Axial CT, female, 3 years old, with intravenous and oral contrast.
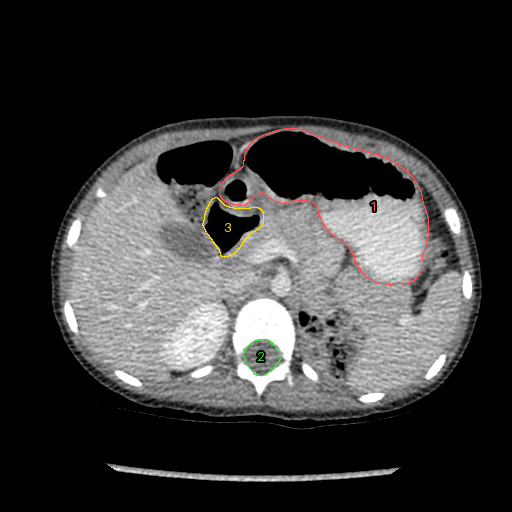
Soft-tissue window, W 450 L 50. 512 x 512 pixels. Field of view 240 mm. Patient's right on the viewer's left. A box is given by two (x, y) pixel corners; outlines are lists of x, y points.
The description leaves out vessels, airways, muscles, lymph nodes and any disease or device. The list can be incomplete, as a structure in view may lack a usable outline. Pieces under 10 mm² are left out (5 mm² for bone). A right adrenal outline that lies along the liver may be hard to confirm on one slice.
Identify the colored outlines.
1: stomach
2: spinal canal
3: duodenum
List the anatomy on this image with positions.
[{"structure": "liver", "location": ["outline (153, 154) (153, 173) (185, 222) (162, 223) (157, 233) (160, 246) (192, 263) (229, 270) (216, 295) (191, 307) (167, 335) (161, 349) (161, 360) (169, 378) (163, 381) (148, 381) (104, 364) (82, 334) (69, 296) (74, 251) (88, 213) (122, 174)"]},
{"structure": "large intestine", "location": ["outline (216, 137) (227, 137) (231, 140) (235, 149) (235, 163) (216, 182) (217, 190) (208, 199) (200, 223) (196, 224) (188, 219) (158, 176) (156, 159) (160, 152) (168, 148)", "outline (340, 306) (354, 322) (363, 327) (361, 350) (345, 372) (341, 385) (324, 376) (315, 366) (298, 356) (294, 319) (294, 313) (297, 310) (332, 313)", "outline (432, 238) (438, 238) (445, 244) (452, 259) (452, 263) (437, 275) (432, 275) (426, 272) (426, 263) (430, 240)"]},
{"structure": "gallbladder", "location": ["outline (167, 224) (185, 224) (198, 230) (214, 247) (217, 253) (216, 258) (210, 262) (193, 260) (170, 251) (164, 247) (160, 240) (160, 230) (162, 226)"]},
{"structure": "right kidney", "location": ["outline (216, 299) (224, 304) (228, 314) (226, 336) (218, 352) (208, 361) (189, 369) (170, 369) (162, 355) (166, 341) (173, 329) (191, 310)"]},
{"structure": "duodenum", "location": ["outline (214, 197) (217, 197) (225, 205) (230, 207) (258, 207) (263, 212) (262, 225) (245, 239) (236, 252) (224, 257) (220, 255) (219, 250) (202, 225) (206, 208)"]},
{"structure": "stomach", "location": ["outline (284, 128) (305, 130) (345, 146) (378, 154) (395, 162) (414, 178) (428, 217) (423, 267) (414, 280) (385, 284) (366, 277) (349, 248) (326, 229) (311, 201) (280, 203) (261, 192) (240, 205) (228, 203) (220, 197) (221, 183) (243, 165) (248, 145) (263, 134)"]},
{"structure": "spinal canal", "location": ["outline (260, 339) (267, 339) (272, 342) (279, 351) (280, 355) (278, 363) (264, 375) (254, 374) (247, 365) (243, 356) (246, 347) (251, 342)"]},
{"structure": "pancreas", "location": ["(249, 228)-(279, 245)", "outline (347, 267) (354, 269) (363, 280) (370, 284) (381, 287) (398, 287) (408, 293) (407, 306) (395, 321) (373, 317) (356, 318) (333, 288) (334, 280)"]},
{"structure": "small intestine", "location": ["outline (259, 195) (277, 206) (310, 204) (321, 228) (343, 245) (341, 265) (329, 282) (333, 294) (339, 300) (332, 310) (303, 309) (286, 302) (293, 289) (289, 269) (298, 263) (299, 258) (286, 242) (281, 230) (277, 226) (266, 224) (265, 209) (253, 203)"]},
{"structure": "spleen", "location": ["outline (454, 270) (460, 279) (461, 312) (449, 348) (429, 365) (418, 380) (406, 387) (362, 394) (352, 389) (346, 378) (362, 355) (366, 322) (409, 323) (420, 313) (435, 283) (445, 273)"]},
{"structure": "skeleton", "location": ["(64, 301)-(77, 331)", "(67, 220)-(80, 245)", "(115, 370)-(140, 386)", "(192, 366)-(211, 378)", "outline (261, 298) (268, 298) (277, 302) (291, 318) (294, 342) (289, 359) (283, 356) (277, 345) (266, 338) (255, 339) (239, 353) (234, 347) (232, 336) (236, 331) (235, 325) (238, 313) (249, 302)", "outline (286, 362) (286, 367) (288, 370) (287, 372) (291, 377) (292, 383) (289, 383) (288, 375) (286, 374) (282, 379) (272, 380) (268, 382) (260, 393) (256, 390) (256, 387) (250, 380) (242, 378) (238, 375) (238, 366) (240, 364) (246, 365) (256, 374) (262, 376)", "(303, 364)-(317, 380)", "(360, 393)-(383, 402)", "(426, 355)-(445, 378)", "(445, 209)-(459, 233)", "(462, 272)-(471, 297)"]},
{"structure": "outer skin contour", "location": ["outline (242, 116) (322, 117) (372, 126) (416, 148) (449, 182) (473, 232) (481, 294) (477, 319) (461, 357) (443, 382) (429, 394) (392, 411) (351, 419) (292, 421) (260, 416) (216, 417) (135, 403) (104, 386) (75, 358) (54, 314) (50, 266) (60, 223) (76, 193) (109, 156) (150, 130) (185, 120)"]}]